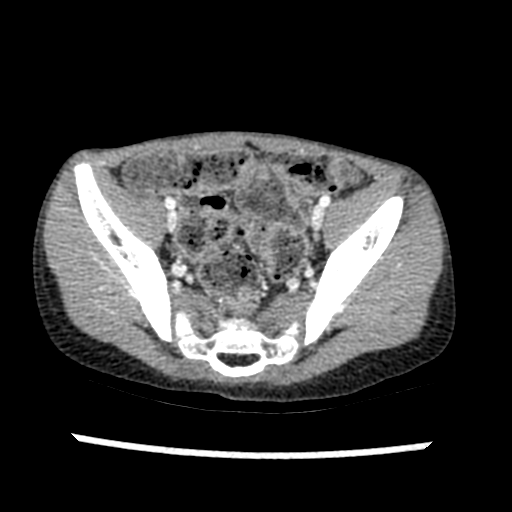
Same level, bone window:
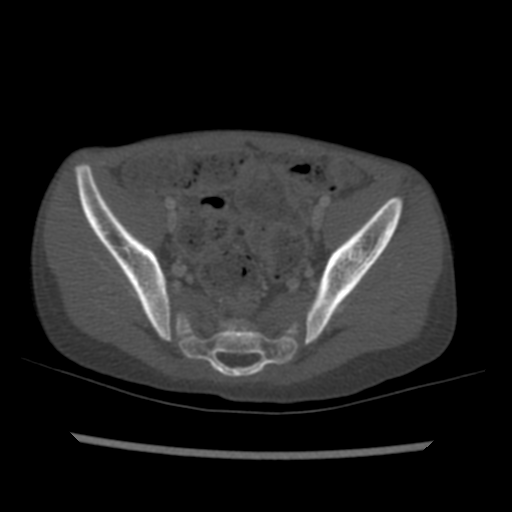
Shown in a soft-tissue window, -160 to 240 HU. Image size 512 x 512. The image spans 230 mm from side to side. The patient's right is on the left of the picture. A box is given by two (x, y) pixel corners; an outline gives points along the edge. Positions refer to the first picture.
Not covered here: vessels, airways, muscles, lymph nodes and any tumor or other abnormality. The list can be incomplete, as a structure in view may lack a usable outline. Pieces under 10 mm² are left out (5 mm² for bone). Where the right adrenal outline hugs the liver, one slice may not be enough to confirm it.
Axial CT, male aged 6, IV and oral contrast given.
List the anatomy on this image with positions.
[{"structure": "small intestine", "location": ["outline (162, 145) (181, 148) (247, 147) (253, 152) (253, 161) (238, 178) (231, 196) (244, 225) (243, 232) (194, 261) (188, 261) (180, 254) (174, 242) (177, 197) (172, 193) (136, 191) (124, 180) (124, 166) (130, 158)"]},
{"structure": "large intestine", "location": ["outline (298, 155) (338, 158) (359, 169) (363, 177) (343, 191) (312, 195) (303, 200) (301, 209) (308, 220) (303, 232) (308, 241) (308, 251) (302, 266) (292, 277) (282, 282) (263, 280) (256, 288) (230, 297) (210, 296) (198, 278) (198, 265) (211, 252) (243, 237) (248, 231) (248, 225) (233, 199) (240, 179) (257, 162)"]},
{"structure": "rectum", "location": ["(222, 294)-(260, 316)"]},
{"structure": "bones", "location": ["outline (82, 163) (89, 164) (101, 194) (115, 215) (150, 247) (157, 258) (169, 297) (170, 341) (163, 339) (152, 326) (128, 279) (84, 215) (74, 171)", "outline (179, 315) (187, 318) (193, 334) (201, 340) (209, 340) (218, 334) (224, 329) (222, 324) (236, 321) (270, 340) (275, 340) (283, 336) (289, 328) (294, 328) (295, 351) (292, 357) (284, 363) (268, 363) (252, 373) (228, 375) (219, 371) (209, 359) (189, 356) (180, 348) (178, 344) (180, 338) (176, 334) (176, 319) with a hole (218, 350) (238, 353) (257, 351) (261, 355) (261, 361) (248, 368) (231, 369) (215, 362) (214, 354)", "outline (395, 196) (401, 198) (402, 209) (387, 247) (354, 290) (339, 303) (317, 338) (305, 344) (306, 313) (316, 294) (316, 287) (312, 283) (316, 285) (319, 282) (331, 253) (386, 200)"]},
{"structure": "skin surface", "location": ["outline (212, 130) (263, 131) (310, 138) (387, 158) (417, 172) (435, 195) (451, 247) (455, 320) (444, 348) (423, 365) (356, 393) (287, 404) (239, 402) (149, 387) (99, 373) (63, 354) (42, 325) (32, 281) (36, 221) (55, 174) (70, 156) (84, 149)"]}]